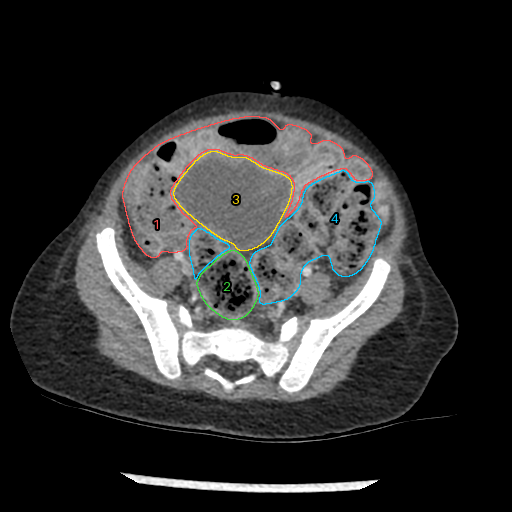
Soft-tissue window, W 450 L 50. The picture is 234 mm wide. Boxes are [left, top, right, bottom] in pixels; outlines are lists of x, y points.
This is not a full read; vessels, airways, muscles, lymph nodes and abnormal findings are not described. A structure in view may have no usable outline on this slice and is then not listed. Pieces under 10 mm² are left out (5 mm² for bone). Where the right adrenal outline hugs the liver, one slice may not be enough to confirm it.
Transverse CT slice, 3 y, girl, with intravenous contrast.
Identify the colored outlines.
1: small intestine
2: rectum
3: urinary bladder
4: large intestine
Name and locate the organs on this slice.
Small intestine: outline 244,116 266,117 280,129 287,124 299,126 311,134 312,143 330,140 342,148 346,158 352,155 362,158 370,167 372,176 356,180 345,168 322,175 304,186 296,206 285,217 294,190 289,175 246,155 208,149 185,168 170,191 177,206 196,225 187,237 186,248 177,252 162,251 156,257 146,255 134,240 122,198 130,170 150,150 170,138
Urinary bladder: outline 210,151 246,157 291,181 290,198 279,222 271,235 257,247 237,249 194,219 174,198 174,188 183,174 195,160
Large intestine: outline 197,228 201,228 209,232 216,238 227,243 229,245 229,248 210,262 198,274 195,279 189,256 189,239 191,234; outline 341,170 356,182 369,181 373,185 374,198 370,205 381,224 369,258 356,273 341,276 332,269 329,257 322,255 303,267 299,287 290,297 260,303 259,287 249,264 252,254 271,243 279,226 300,205 309,185
Rectum: outline 230,250 235,250 244,257 258,291 257,299 251,310 238,319 227,319 212,310 203,300 196,284 200,274 218,257
Bones: outline 107,227 114,231 114,241 121,262 138,287 150,297 163,300 167,304 167,313 178,334 179,375 176,377 170,378 158,368 141,320 105,270 97,247 96,235; [178, 306, 191, 327]; outline 293,317 297,321 297,330 288,340 280,343 287,349 286,360 271,375 267,375 261,364 252,357 244,360 229,360 215,353 205,353 195,363 190,364 182,352 184,334 189,331 208,334 224,329 239,329 248,332 265,344 275,345 281,342 280,335 283,324; outline 207,369 218,374 226,381 232,384 232,386 229,389 227,389 218,380 207,375 205,373; [238, 376, 253, 383]; outline 377,260 385,262 388,271 374,301 331,339 301,388 291,392 284,389 280,385 280,381 289,367 310,321 330,318 356,298 368,282
Skin surface: outline 255,90 270,100 282,96 303,96 339,111 373,141 402,182 415,214 423,249 453,304 457,321 453,343 419,398 405,413 385,423 306,441 264,442 151,427 91,411 43,388 26,366 12,328 14,302 33,263 75,216 107,167 144,131 196,99 217,93